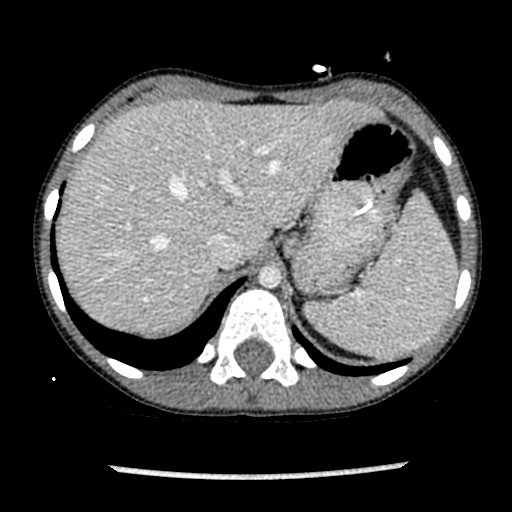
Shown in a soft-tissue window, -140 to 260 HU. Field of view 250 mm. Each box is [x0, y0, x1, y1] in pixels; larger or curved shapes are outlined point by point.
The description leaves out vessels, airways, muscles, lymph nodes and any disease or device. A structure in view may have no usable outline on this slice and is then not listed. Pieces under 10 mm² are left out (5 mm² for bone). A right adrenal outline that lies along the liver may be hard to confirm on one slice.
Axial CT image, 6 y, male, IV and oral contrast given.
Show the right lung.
Outline 235,283 237,286 229,296 213,334 205,341 201,350 186,363 166,369 148,369 131,365 101,351 74,322 64,300 66,294 81,313 102,328 140,340 164,340 189,328 227,288.
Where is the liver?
Outline 164,96 229,105 285,106 355,100 378,106 384,116 349,136 336,164 304,206 289,220 269,227 238,264 221,269 198,306 184,321 165,334 149,336 107,325 78,303 64,275 59,228 72,176 99,134 126,110 147,99.
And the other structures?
- Spinal canal: [235, 343, 272, 375]
- Pancreas: [284, 232, 299, 257]
- Stomach: outline 380,124 396,130 410,147 410,160 401,180 391,228 378,251 341,288 324,294 307,293 295,279 292,261 304,238 314,203 335,173 352,137
- Left lung: outline 297,333 300,334 323,357 329,359 336,364 340,364 342,366 349,366 351,368 372,368 374,366 384,365 390,365 391,367 377,373 364,373 360,375 336,373 328,369 325,369 310,356 306,348 297,339
- Spleen: outline 416,190 421,190 429,200 457,260 458,281 451,307 433,332 414,345 377,355 350,351 320,332 306,318 303,305 343,296 356,288 388,241 406,203
- Skeleton: [44, 190, 58, 219]; [48, 272, 64, 310]; [73, 124, 93, 150]; [108, 359, 141, 378]; [200, 344, 214, 361]; outline 251,290 266,291 280,305 290,342 289,363 298,376 291,385 285,386 275,378 262,377 262,373 275,359 275,354 272,346 258,333 245,338 233,350 233,357 244,375 231,376 221,384 211,379 210,374 219,358 220,335 230,308 239,296; [294, 348, 314, 367]; [372, 366, 406, 385]; [434, 137, 451, 165]; [455, 270, 470, 307]; [456, 196, 470, 220]
- Outer skin contour: outline 156,68 183,68 252,84 283,84 299,80 323,82 351,71 372,72 401,84 423,103 450,136 465,164 479,207 482,241 481,275 472,311 456,341 433,367 391,397 346,413 201,417 161,411 132,399 102,378 72,350 52,321 38,284 34,256 34,214 38,195 54,157 78,121 120,84